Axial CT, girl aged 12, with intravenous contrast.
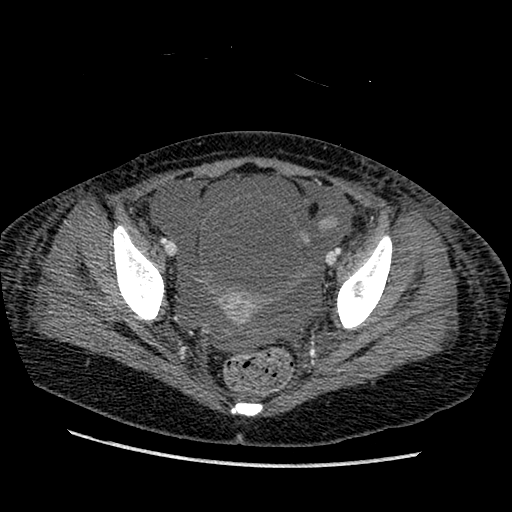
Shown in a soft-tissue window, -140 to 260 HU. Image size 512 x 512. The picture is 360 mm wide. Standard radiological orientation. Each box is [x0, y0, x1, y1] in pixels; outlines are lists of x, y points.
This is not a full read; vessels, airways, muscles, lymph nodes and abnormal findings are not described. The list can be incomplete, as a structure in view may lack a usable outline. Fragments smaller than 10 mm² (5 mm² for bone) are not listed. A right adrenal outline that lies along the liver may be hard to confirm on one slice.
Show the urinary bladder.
Outline 249,194 264,194 285,203 299,228 303,249 303,261 293,285 282,295 268,300 242,300 220,294 207,278 198,252 200,230 209,211 221,202.
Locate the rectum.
Outline 269,346 285,348 293,359 294,368 287,383 278,391 260,397 248,398 231,392 223,382 223,368 226,361 233,356.
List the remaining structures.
Skeleton: outline 118,226 124,229 131,242 151,262 163,281 162,301 157,314 151,319 137,317 138,315 123,298 119,289 113,241 113,233; [232, 403, 261, 415]; outline 386,236 390,239 392,251 389,271 380,298 361,323 352,328 346,328 343,326 337,312 338,292 344,282 370,257 380,240
Outer skin contour: outline 242,130 307,136 379,162 433,195 491,247 510,275 510,295 491,354 465,399 407,427 387,429 321,447 272,449 199,443 143,431 56,397 35,383 16,344 1,295 1,232 44,200 137,156 196,136